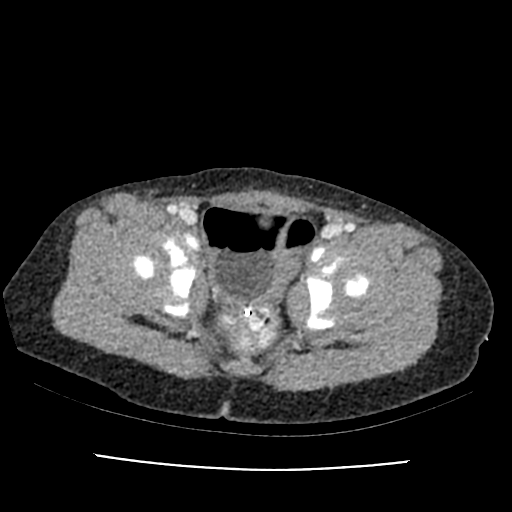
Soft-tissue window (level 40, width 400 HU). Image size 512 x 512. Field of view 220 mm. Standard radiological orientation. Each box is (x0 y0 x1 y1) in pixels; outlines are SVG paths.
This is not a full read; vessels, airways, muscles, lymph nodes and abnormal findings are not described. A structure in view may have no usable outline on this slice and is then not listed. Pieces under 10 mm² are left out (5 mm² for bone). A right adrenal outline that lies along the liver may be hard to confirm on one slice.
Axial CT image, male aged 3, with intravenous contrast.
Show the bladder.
Outline M239 241L251 242L261 246L272 256L276 264L275 279L269 292L262 298L247 303L237 302L227 297L219 289L214 279L216 255L229 244Z; area 5.8 cm².
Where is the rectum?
Outline M235 305H264L272 307L278 312L281 332L270 349L256 356L245 357L233 353L223 345L216 333L214 322L217 314L223 308Z; area 5.3 cm².
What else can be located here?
- Small bowel: outline M212 205L280 211L307 216L316 222L315 239L304 251L300 270L278 302L268 301L276 282L278 263L263 245L239 239L225 244L211 255L202 253L198 220L202 211Z; area 10.3 cm²
- Bone: (133 255 154 279); (164 239 186 267); (165 303 188 315); (170 267 195 297); (186 235 197 248); (307 277 333 328); (311 248 323 261); (322 258 340 274); (345 275 368 297)
- Body surface (skin): outline M224 167L272 170L347 188L406 213L459 248L484 278L492 300L489 331L466 377L441 393L369 417L304 426L251 425L189 418L139 407L95 383L33 357L18 344L4 309L2 293L40 236L60 213L87 196L121 184Z